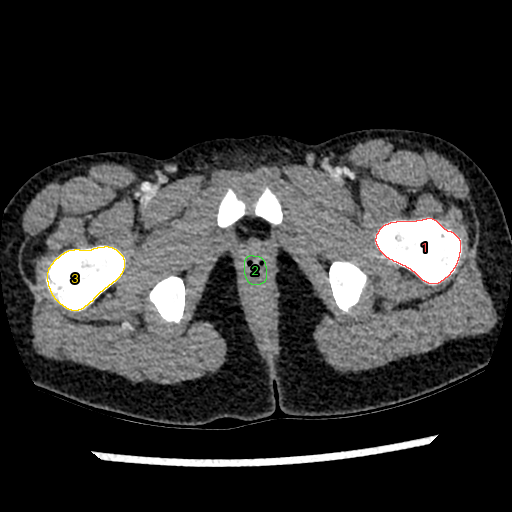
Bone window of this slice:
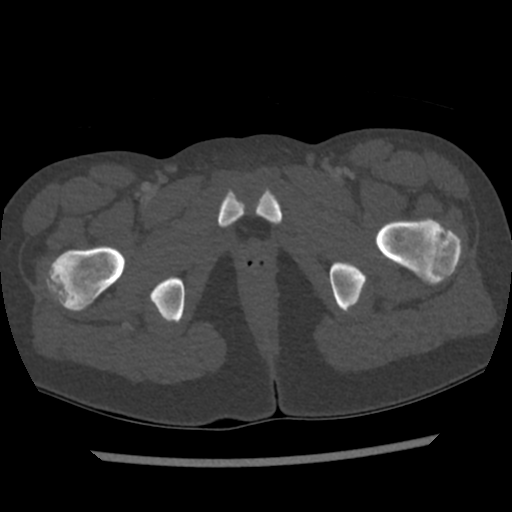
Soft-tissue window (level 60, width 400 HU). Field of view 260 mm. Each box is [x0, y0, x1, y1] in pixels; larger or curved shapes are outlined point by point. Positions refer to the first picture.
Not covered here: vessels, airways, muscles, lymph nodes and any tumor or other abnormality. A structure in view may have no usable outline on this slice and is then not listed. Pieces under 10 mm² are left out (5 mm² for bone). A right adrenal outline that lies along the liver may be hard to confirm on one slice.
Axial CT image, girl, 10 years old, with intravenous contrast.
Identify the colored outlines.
1: left proximal femur
2: rectum
3: right proximal femur
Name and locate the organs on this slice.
Rectum: [244, 255, 266, 284]. Right proximal femur at outline 104,246 116,249 123,256 124,268 120,276 81,309 71,310 60,304 52,295 47,281 48,268 53,261 68,250 90,250. Left proximal femur at outline 426,218 436,220 460,240 460,252 455,267 438,283 428,283 409,268 389,259 379,250 375,241 376,234 385,224. Other bones: [149, 276, 185, 322]; [217, 190, 245, 227]; [255, 188, 282, 224]; [329, 261, 366, 311]. The skin surface is at outline 365,129 411,130 451,143 483,172 510,221 510,300 491,353 476,374 416,401 363,415 331,419 280,415 255,422 221,421 191,428 168,427 85,408 55,397 37,385 18,349 1,300 0,271 1,213 33,175 62,160 101,152 165,157 214,139 275,135 303,142 320,142.